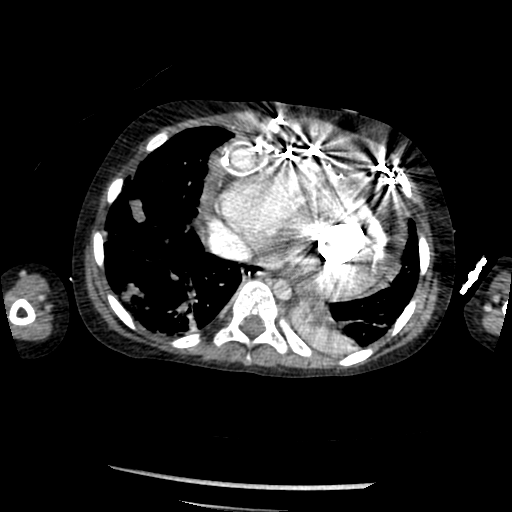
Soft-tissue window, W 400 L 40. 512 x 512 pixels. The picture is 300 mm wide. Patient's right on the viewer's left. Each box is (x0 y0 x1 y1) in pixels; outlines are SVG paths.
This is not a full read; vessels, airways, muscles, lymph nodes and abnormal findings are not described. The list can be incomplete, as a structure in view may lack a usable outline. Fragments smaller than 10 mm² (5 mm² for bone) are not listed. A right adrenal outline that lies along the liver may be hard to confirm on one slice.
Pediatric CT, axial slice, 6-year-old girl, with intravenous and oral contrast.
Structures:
[{"structure": "vertebral canal", "location": ["(241 315 262 336)"]},
{"structure": "right lung", "location": ["outline M197 126H219L232 135L209 158L192 225L209 252L240 266L241 281L208 324L199 327L190 322L184 331L169 335L143 326L132 312L130 295L114 291L109 284L108 212L126 178L149 153L176 133Z"]},
{"structure": "left lung", "location": ["outline M411 222L417 233L419 256V275L415 290L385 333L371 343L361 345L350 337L345 332L343 324L332 316L330 306L335 302L368 296L383 289L392 281L400 268L408 225Z"]},
{"structure": "heart", "location": ["outline M302 160H329L357 168L379 182L392 197L403 224L404 245L395 275L382 287L341 298L317 295L265 261L210 205L216 192L251 174Z"]},
{"structure": "esophagus", "location": ["(243 262 270 279)"]},
{"structure": "bone", "location": ["(10 299 35 325)", "(93 233 103 264)", "(107 179 121 201)", "outline M108 296H112L129 315L133 324L132 328L127 325L113 310L110 305Z", "(147 134 166 150)", "(173 336 198 348)", "outline M250 281L261 282L271 292L277 309L273 324L286 346L283 353L279 352L269 343L254 342L266 329L264 321L258 312H250L238 324V329L247 337V342L230 339L217 345L214 341L217 334L231 323L234 316L233 307L238 294L244 285Z", "outline M281 320H283L309 348L311 353L308 356L300 355L292 349L288 342L286 334L280 324Z", "outline M367 349L371 350V353L365 359L350 365H343L340 363L350 354L356 351Z", "outline M412 301L415 302V307L412 314L405 324L395 334H393L392 333L398 318Z", "(396 168 409 193)", "(419 238 429 273)"]},
{"structure": "body surface (skin)", "location": ["outline M178 100L283 102L342 108L378 120L408 139L435 174L455 238L457 269L453 274L452 300L435 332L413 354L396 363L341 377H272L156 358L141 359L111 349L77 320L69 325L54 349L39 357L25 355L16 343L1 301V275L20 264H39L65 275L73 259L74 232L82 203L108 151L124 129L139 116Z", "(464 258 510 343)"]}]